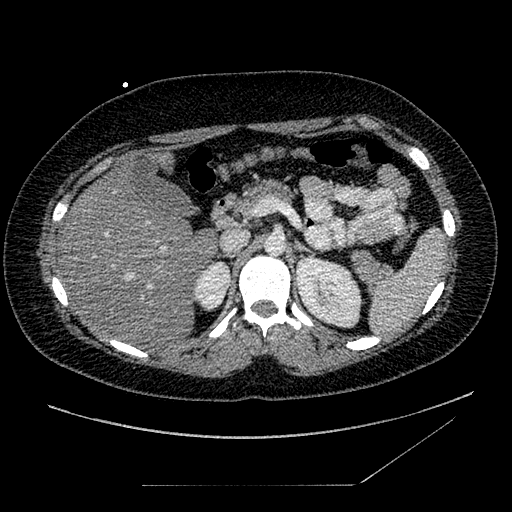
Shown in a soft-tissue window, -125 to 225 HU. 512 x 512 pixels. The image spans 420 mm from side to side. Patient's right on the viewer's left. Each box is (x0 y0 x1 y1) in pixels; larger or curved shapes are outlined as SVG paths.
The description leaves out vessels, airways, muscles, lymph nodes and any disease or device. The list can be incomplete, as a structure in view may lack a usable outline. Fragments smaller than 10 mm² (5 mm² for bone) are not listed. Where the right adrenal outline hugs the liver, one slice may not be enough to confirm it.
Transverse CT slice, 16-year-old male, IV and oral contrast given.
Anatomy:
- Liver: outline M135 152H169L174 158L175 168L168 174L152 159L142 155L137 157L129 173L133 190L158 210L187 222L192 234L212 229L218 232L220 239V254L203 265L193 278L189 342L183 350L165 358L150 356L130 343L106 335L91 324L70 299L57 262L58 231L74 201L113 165Z
- Gallbladder: outline M140 158L152 161L157 168L155 175L173 183L181 189L197 207V211L188 217H180L156 207L140 196L135 191L131 179L134 163Z
- Large intestine: outline M359 134L385 139L397 152V158L381 165L358 164L348 168L298 158L271 159L252 167L235 180L219 181L213 191L204 194L196 192L186 177L187 157L195 147L202 144H210L219 160H227L262 146H285Z; outline M414 216L416 217L418 222L417 231L408 244L401 251L395 253L393 250L394 242L400 237L408 222Z
- Right kidney: (194 261 230 310)
- Duodenum: (212 191 236 229)
- Pancreas: outline M264 180H277L287 184L291 188V202L288 203L277 197H269L264 199L252 212L243 217L239 209L240 198L243 192L251 185Z; (351 249 391 283)
- Spinal canal: (253 300 275 316)
- Left adrenal gland: outline M295 236L315 253L313 255L304 252L298 253L295 250Z
- Left kidney: outline M307 257L345 267L357 283L360 306L357 323L353 327L342 328L326 323L314 316L304 305L298 292L296 267L301 259Z
- Small intestine: outline M385 165L398 169L411 186V192L401 204L405 219L401 230L384 240L327 253L314 251L304 235V199L298 186L299 178L310 175L340 184L371 186L376 182L378 169Z
- Spleen: outline M432 227L442 230L446 253L441 271L421 311L400 331L390 334L372 333L369 318L374 292L405 264L420 236Z
- Skeleton: outline M54 279L59 281L65 292L67 299L65 303L61 302L54 292L52 285V281Z; (54 204 65 219); outline M114 340L124 344H128L143 353L144 355L138 356L122 351L112 344Z; outline M232 311L233 314L228 319L225 329L219 335L213 337L211 335V332Z; outline M260 256L279 260L286 267L289 273V292L285 304V313L292 318L294 316L292 307L296 306L311 321L309 325L302 323L296 328L287 322L274 323L264 332L258 324L246 318L244 300L240 290V275L250 260Z with a hole M260 300H270L278 309L277 312L267 318L255 313L251 306Z; (348 337 377 349); (410 149 427 168); outline M438 284L443 285L441 293L433 305L425 311L424 309L428 298Z; (444 211 453 234)
- Outer skin contour: outline M264 70H318L370 80L412 102L457 142L487 191L497 230L493 285L475 327L448 355L420 371L364 391L302 401L246 399L231 403H189L155 399L107 387L53 363L31 344L20 328L1 270V248L8 218L20 188L34 166L85 114L127 89L176 76Z